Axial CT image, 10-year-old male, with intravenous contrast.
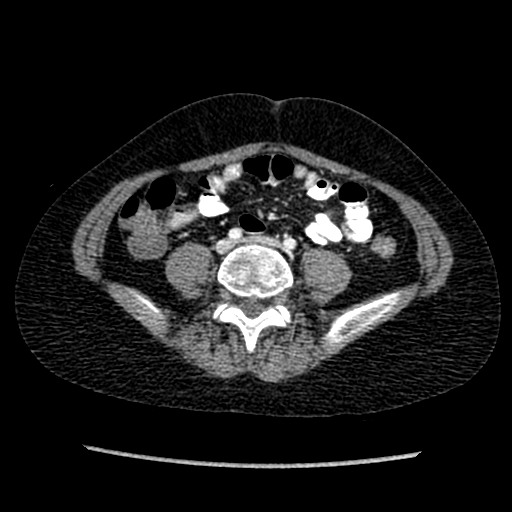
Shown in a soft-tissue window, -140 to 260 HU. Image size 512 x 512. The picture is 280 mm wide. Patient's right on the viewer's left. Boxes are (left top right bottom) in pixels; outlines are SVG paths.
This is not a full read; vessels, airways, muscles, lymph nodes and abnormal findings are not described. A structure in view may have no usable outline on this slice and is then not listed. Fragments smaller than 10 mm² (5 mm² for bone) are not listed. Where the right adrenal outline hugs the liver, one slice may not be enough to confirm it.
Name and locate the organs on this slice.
- Large intestine: outline M172 174L176 178L175 201L179 204L187 203L197 215L166 234L167 247L159 257L154 259L136 257L128 248L131 232L118 224L120 209L130 196L143 191L150 182Z; outline M377 234H386L393 239L395 244V251L393 255L388 259H381L372 248V241Z
- Small intestine: outline M272 153L284 154L334 182L353 180L364 185L369 193L367 204L371 233L368 238L357 242L342 238L327 245L311 240L304 230L315 215L327 212L332 221L340 226L343 206L335 195L324 202L310 197L303 188V180L298 178H288L271 186L261 185L252 176L243 174L238 182L228 183L220 196L228 211L204 215L194 206L203 191L197 183L199 175L217 173L226 164Z; outline M243 212L254 214L263 220L267 225V231L264 233H248L242 230L238 225L237 216Z
- Bones: outline M139 298L151 302L159 308L165 317L163 325H153L152 321L143 313L141 306L137 303V300Z; outline M223 304L226 305L224 308L225 309L229 307H235L250 319L256 318L262 312L267 311L270 308L278 311L279 310L276 306L283 304L286 306L289 314V321H287L285 325L270 324L264 326L259 331L254 345L255 346L250 351L246 346L244 335L241 329L235 323L230 321H223L218 315L214 317V312L219 306Z; outline M254 244L274 250L282 257L292 277L291 285L275 295L260 297L240 295L231 291L219 281L218 272L224 259L239 246Z; outline M396 293H399V299L392 311L387 312L371 323L353 330L347 335L345 339L338 343L332 346L326 345V335L334 323L345 313L375 300L381 299L387 294Z
- Skin surface: outline M234 93L271 98H322L348 106L399 138L462 202L480 228L491 252L500 300L495 343L486 362L472 378L436 397L378 413L268 417L205 413L133 403L69 383L37 360L21 335L14 294L22 255L45 211L81 175L161 117L197 100Z